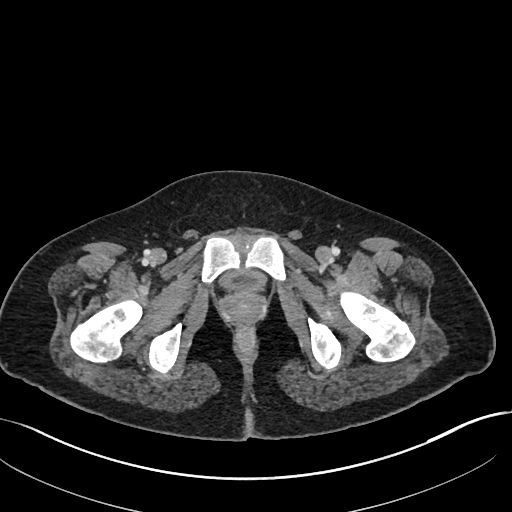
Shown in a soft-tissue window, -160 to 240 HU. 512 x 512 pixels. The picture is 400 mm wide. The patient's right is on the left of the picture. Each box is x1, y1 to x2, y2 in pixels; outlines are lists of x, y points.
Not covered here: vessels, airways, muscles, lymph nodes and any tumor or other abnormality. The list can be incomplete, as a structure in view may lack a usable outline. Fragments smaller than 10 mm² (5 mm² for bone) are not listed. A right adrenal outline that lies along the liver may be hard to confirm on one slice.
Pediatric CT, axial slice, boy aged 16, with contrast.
Anatomy:
[{"structure": "urinary bladder", "location": ["x1=218 y1=269 x2=267 y2=291"]},
{"structure": "prostate", "location": ["x1=224 y1=294 x2=261 y2=322"]},
{"structure": "right proximal femur", "location": ["outline [128, 301, 139, 305, 141, 316, 119, 338, 121, 354, 117, 358, 105, 362, 92, 361, 82, 357, 72, 348, 71, 335, 79, 325, 110, 307]"]},
{"structure": "left proximal femur", "location": ["outline [343, 292, 358, 294, 389, 310, 399, 318, 407, 326, 414, 339, 410, 350, 400, 358, 387, 361, 375, 360, 369, 357, 366, 348, 372, 339, 347, 317, 340, 300]"]},
{"structure": "other bones", "location": ["x1=149 y1=323 x2=181 y2=372", "x1=202 y1=238 x2=239 y2=282", "x1=246 y1=238 x2=285 y2=280", "x1=308 y1=318 x2=341 y2=368"]},
{"structure": "skin surface", "location": ["outline [219, 170, 261, 172, 296, 180, 388, 216, 436, 242, 465, 273, 491, 319, 495, 349, 489, 364, 442, 393, 374, 423, 300, 439, 242, 441, 201, 441, 119, 425, 59, 401, 1, 370, 1, 299, 33, 254, 55, 238, 127, 208, 177, 180]"]}]